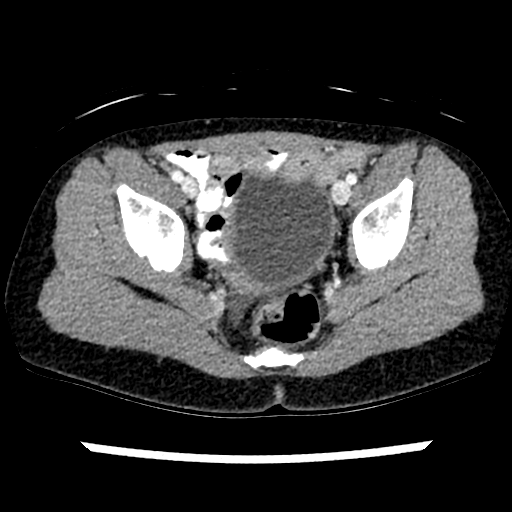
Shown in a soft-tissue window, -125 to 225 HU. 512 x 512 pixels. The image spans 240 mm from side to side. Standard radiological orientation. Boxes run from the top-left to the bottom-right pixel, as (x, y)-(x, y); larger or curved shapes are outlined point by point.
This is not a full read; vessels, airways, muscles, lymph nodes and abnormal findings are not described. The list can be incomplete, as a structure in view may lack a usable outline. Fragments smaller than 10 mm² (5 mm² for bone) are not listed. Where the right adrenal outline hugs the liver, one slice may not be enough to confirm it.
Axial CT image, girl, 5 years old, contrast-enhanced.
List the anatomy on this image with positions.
Small intestine: outline (270, 145) (330, 151) (357, 147) (362, 150) (366, 165) (360, 170) (349, 170) (328, 187) (273, 177) (247, 177) (240, 182) (227, 215) (227, 251) (239, 276) (263, 295) (259, 298) (238, 298) (230, 293) (223, 276) (196, 251) (198, 182) (166, 161) (163, 155) (188, 147) (256, 149); 21.0 cm². The urinary bladder is at outline (250, 179) (311, 184) (322, 188) (331, 200) (335, 218) (332, 248) (314, 272) (291, 287) (280, 290) (255, 287) (239, 273) (232, 260) (228, 239) (230, 213) (241, 184); 21.7 cm². Rectum at outline (292, 289) (306, 289) (317, 296) (321, 310) (321, 324) (318, 334) (309, 343) (299, 348) (285, 348) (257, 342) (254, 338) (254, 328) (262, 309) (270, 299); 7.1 cm². Bones: outline (122, 184) (136, 193) (165, 205) (181, 220) (184, 227) (182, 258) (172, 271) (154, 269) (148, 257) (140, 256) (129, 244) (116, 191); outline (270, 348) (275, 348) (284, 354) (288, 355) (300, 354) (303, 356) (303, 358) (294, 365) (259, 365) (256, 367) (253, 367) (244, 360) (245, 357) (255, 357); outline (405, 178) (412, 182) (412, 199) (404, 242) (395, 257) (389, 259) (384, 265) (372, 269) (364, 267) (355, 253) (353, 222) (367, 205) (395, 189). Skin surface: outline (234, 116) (317, 118) (398, 126) (437, 138) (469, 157) (510, 215) (510, 301) (486, 359) (451, 379) (367, 405) (326, 411) (274, 409) (236, 414) (201, 413) (142, 401) (52, 373) (28, 361) (14, 337) (4, 306) (3, 291) (29, 216) (56, 170) (84, 149) (119, 132) (183, 120).